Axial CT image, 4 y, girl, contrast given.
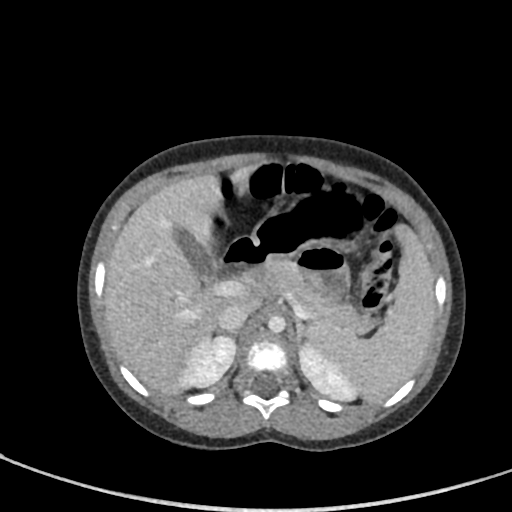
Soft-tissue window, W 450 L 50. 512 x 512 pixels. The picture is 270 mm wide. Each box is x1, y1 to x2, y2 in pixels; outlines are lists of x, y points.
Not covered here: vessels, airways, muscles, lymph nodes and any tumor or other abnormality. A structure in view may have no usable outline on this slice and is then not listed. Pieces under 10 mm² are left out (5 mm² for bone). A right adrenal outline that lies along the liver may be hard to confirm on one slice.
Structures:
| Structure | Location |
|---|---|
| Liver | outline [210, 174, 218, 177, 221, 191, 219, 208, 211, 223, 210, 241, 204, 244, 192, 229, 177, 222, 170, 232, 173, 242, 200, 285, 208, 286, 216, 281, 234, 282, 252, 271, 262, 281, 267, 296, 247, 314, 233, 305, 219, 311, 212, 332, 196, 341, 186, 354, 176, 376, 178, 393, 171, 396, 150, 388, 117, 357, 104, 313, 104, 289, 118, 237, 138, 208, 169, 186]; outline [262, 160, 265, 161, 248, 174, 248, 189, 242, 194, 239, 193, 234, 185, 231, 174, 240, 167] |
| Gallbladder | outline [178, 224, 187, 228, 210, 254, 214, 264, 215, 275, 208, 283, 201, 283, 197, 279, 178, 247, 173, 236, 173, 230] |
| Right kidney | outline [220, 335, 228, 336, 236, 343, 235, 355, 226, 372, 209, 386, 192, 387, 189, 389, 182, 388, 178, 377, 192, 348, 201, 340] |
| Large intestine | x1=213 y1=215 x2=226 y2=230; x1=220 y1=171 x2=234 y2=199; outline [271, 160, 305, 162, 330, 178, 345, 182, 347, 189, 326, 188, 272, 199, 255, 199, 249, 192, 250, 174]; outline [372, 192, 388, 202, 396, 210, 398, 217, 391, 228, 395, 259, 393, 276, 387, 295, 377, 311, 364, 314, 358, 303, 358, 286, 362, 270, 370, 258, 371, 247, 377, 237, 365, 219, 363, 200, 367, 194] |
| Duodenum | outline [244, 234, 251, 236, 265, 252, 266, 256, 264, 262, 258, 266, 251, 267, 237, 279, 219, 279, 217, 275, 217, 264, 222, 253, 232, 239] |
| Spinal canal | outline [262, 374, 269, 374, 274, 378, 276, 390, 274, 394, 271, 396, 262, 397, 258, 395, 253, 389, 253, 381] |
| Stomach | outline [320, 191, 347, 192, 358, 199, 363, 215, 363, 226, 359, 235, 351, 241, 317, 239, 290, 253, 267, 252, 253, 235, 256, 225, 266, 217, 287, 210, 298, 199] |
| Pancreas | outline [268, 255, 292, 261, 303, 279, 324, 302, 354, 308, 361, 315, 370, 318, 371, 328, 365, 333, 358, 334, 353, 340, 336, 347, 324, 348, 316, 344, 307, 337, 310, 315, 297, 299, 289, 293, 270, 293, 257, 272, 256, 270, 266, 262] |
| Left adrenal gland | x1=295 y1=317 x2=300 y2=344 |
| Small intestine | outline [316, 246, 333, 248, 339, 251, 347, 261, 351, 275, 351, 283, 347, 294, 340, 302, 331, 302, 322, 298, 304, 277, 296, 262, 296, 258, 300, 252] |
| Left kidney | outline [307, 342, 312, 343, 321, 350, 352, 380, 358, 390, 357, 395, 353, 399, 343, 401, 328, 397, 312, 385, 306, 377, 300, 362, 300, 349, 302, 345] |
| Spleen | outline [401, 223, 419, 238, 429, 260, 435, 294, 434, 323, 425, 355, 415, 372, 385, 402, 375, 403, 360, 395, 358, 385, 326, 351, 357, 340, 368, 342, 386, 323, 388, 309, 395, 303, 394, 289, 400, 281, 398, 269, 403, 252, 394, 227] |
| Skeleton | x1=95 y1=263 x2=104 y2=295; outline [122, 367, 124, 367, 139, 382, 147, 392, 147, 395, 140, 393, 127, 381, 121, 372]; x1=188 y1=393 x2=213 y2=404; outline [282, 391, 285, 391, 287, 393, 286, 399, 288, 402, 286, 404, 276, 407, 270, 412, 267, 418, 265, 418, 255, 406, 247, 404, 243, 401, 245, 397, 252, 394, 263, 400, 270, 400, 276, 397]; outline [265, 342, 277, 345, 284, 353, 285, 363, 281, 367, 275, 369, 257, 369, 249, 364, 249, 356, 252, 347, 255, 344, 259, 345]; x1=318 y1=399 x2=341 y2=411; x1=385 y1=380 x2=413 y2=406; x1=435 y1=278 x2=445 y2=304 |
| Outer skin contour | outline [247, 134, 328, 138, 379, 154, 414, 179, 439, 210, 453, 235, 465, 284, 465, 317, 457, 357, 447, 378, 426, 406, 409, 422, 383, 437, 332, 451, 309, 451, 274, 443, 221, 451, 185, 447, 156, 436, 130, 418, 106, 391, 90, 364, 78, 316, 78, 268, 86, 234, 104, 200, 138, 165, 163, 150, 201, 139] |